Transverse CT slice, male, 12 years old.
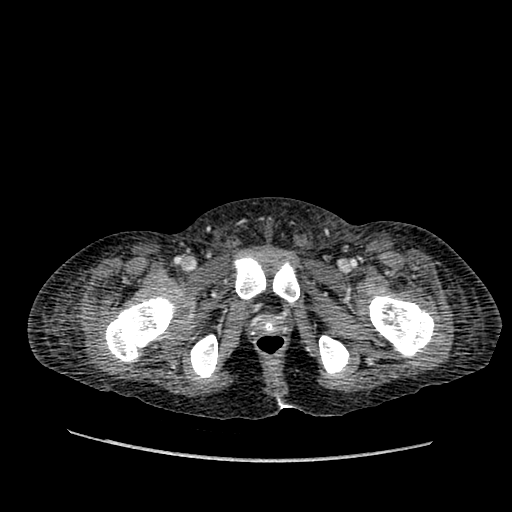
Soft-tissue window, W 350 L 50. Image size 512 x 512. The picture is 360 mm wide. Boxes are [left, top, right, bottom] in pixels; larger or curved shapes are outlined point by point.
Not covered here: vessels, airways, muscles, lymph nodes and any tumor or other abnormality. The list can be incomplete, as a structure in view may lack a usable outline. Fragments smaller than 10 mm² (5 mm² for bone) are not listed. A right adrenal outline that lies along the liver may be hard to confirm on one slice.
Structures:
- Rectum: outline 262,334 283,335 287,340 281,361 281,380 279,382 270,382 266,379 259,353 254,346 254,339; area 5.7 cm²
- Prostate gland: outline 260,316 282,317 285,320 285,327 281,332 257,331 253,327 253,322 256,318; area 2.5 cm²
- Upper right femur: outline 155,298 165,298 170,304 172,314 167,328 142,347 137,346 138,356 135,359 122,361 108,348 106,340 107,326 127,309 140,302; area 13.3 cm²
- Upper left femur: outline 379,296 413,304 432,318 433,328 431,336 427,343 414,355 405,356 401,354 396,346 373,325 369,311 370,303; area 12.8 cm²
- Remaining bones: outline 209,335 213,335 217,341 218,355 215,368 211,374 208,377 201,377 195,372 192,367 190,353 193,347 200,340; outline 243,258 251,258 257,262 265,276 266,282 264,289 249,298 241,297 235,290 238,274 236,261; outline 285,264 288,264 292,269 292,272 299,287 298,297 291,302 275,292 273,289 274,277; outline 322,336 327,336 339,342 349,354 347,363 338,372 330,374 322,362 319,350 319,339
- Body surface (skin): outline 259,197 301,200 354,224 380,221 412,224 440,238 482,281 499,312 499,332 486,363 452,381 430,385 342,415 320,417 297,409 284,409 259,419 213,419 176,413 132,397 93,389 53,371 37,359 28,340 28,317 32,304 48,278 78,251 119,232 177,232 217,206